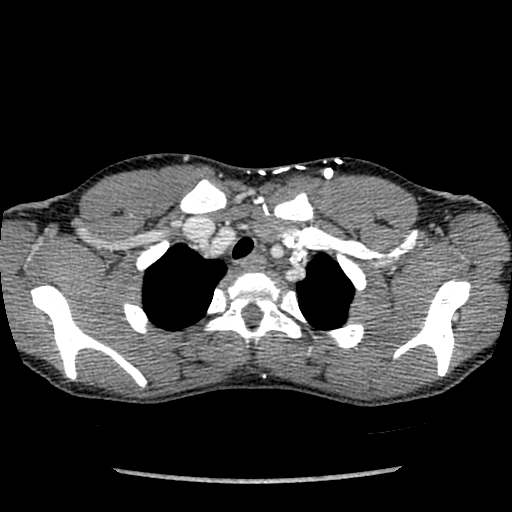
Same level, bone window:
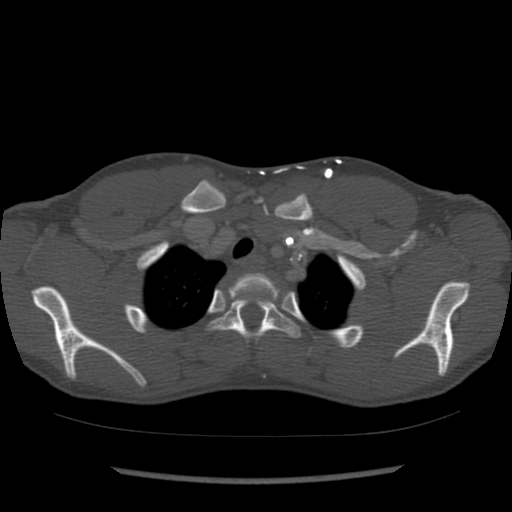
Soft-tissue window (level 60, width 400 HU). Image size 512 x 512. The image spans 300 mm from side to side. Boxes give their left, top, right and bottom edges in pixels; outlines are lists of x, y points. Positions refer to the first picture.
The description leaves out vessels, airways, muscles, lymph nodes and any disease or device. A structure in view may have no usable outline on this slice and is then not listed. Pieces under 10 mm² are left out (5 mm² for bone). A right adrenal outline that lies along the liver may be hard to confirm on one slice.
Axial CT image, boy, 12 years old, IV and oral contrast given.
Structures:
[{"structure": "right lung", "location": ["outline (178, 245) (185, 246) (204, 260) (222, 262) (225, 272) (214, 286) (205, 312) (189, 325) (169, 329) (157, 325) (148, 316) (144, 305) (144, 282) (147, 270)"]},
{"structure": "spinal canal", "location": ["left=241, top=305, right=263, bottom=323"]},
{"structure": "esophagus", "location": ["left=241, top=253, right=266, bottom=272"]},
{"structure": "left lung", "location": ["outline (319, 254) (324, 254) (336, 263) (353, 288) (345, 319) (337, 327) (331, 329) (321, 329) (310, 323) (300, 308) (298, 296) (298, 285) (306, 278) (308, 266)"]},
{"structure": "bones", "location": ["outline (40, 286) (50, 286) (57, 290) (67, 302) (75, 325) (85, 335) (121, 356) (142, 375) (145, 383) (140, 385) (108, 354) (92, 347) (82, 347) (78, 350) (74, 359) (75, 376) (69, 377) (66, 374) (62, 356) (57, 348) (51, 319) (32, 300) (32, 291)", "left=124, top=304, right=146, bottom=332", "outline (164, 241) (168, 244) (166, 250) (146, 267) (139, 268) (137, 266) (138, 258) (151, 247)", "left=181, top=180, right=225, bottom=213", "outline (248, 273) (262, 273) (268, 277) (277, 289) (277, 296) (274, 298) (263, 288) (241, 290) (238, 293) (237, 296) (239, 298) (245, 298) (247, 300) (240, 312) (245, 328) (250, 334) (247, 337) (232, 329) (209, 329) (208, 325) (210, 322) (222, 314) (220, 312) (209, 311) (214, 292) (220, 290) (223, 293) (227, 309) (233, 300) (228, 290) (239, 277)", "outline (289, 292) (294, 293) (298, 308) (303, 318) (298, 319) (285, 310) (281, 311) (285, 316) (297, 325) (300, 333) (299, 336) (292, 337) (285, 332) (276, 329) (270, 329) (262, 335) (257, 335) (256, 332) (260, 326) (263, 317) (263, 312) (258, 304) (258, 301) (271, 300) (279, 308) (284, 296)", "left=274, top=194, right=311, bottom=220", "left=332, top=324, right=362, bottom=347", "outline (339, 256) (344, 257) (359, 268) (365, 277) (365, 286) (363, 288) (359, 289) (346, 274) (338, 261)", "outline (450, 281) (467, 282) (469, 284) (469, 294) (466, 300) (454, 311) (451, 318) (453, 347) (447, 370) (441, 375) (438, 373) (435, 352) (427, 344) (418, 344) (397, 356) (394, 354) (401, 346) (422, 330) (433, 299) (440, 288)"]},
{"structure": "skin surface", "location": ["outline (154, 153) (193, 154) (243, 167) (271, 167) (327, 157) (358, 158) (379, 164) (423, 186) (481, 200) (510, 226) (511, 240) (510, 299) (491, 353) (473, 372) (442, 393) (381, 406) (357, 406) (277, 389) (219, 390) (172, 401) (140, 404) (79, 397) (55, 387) (23, 360) (1, 299) (1, 216) (18, 204) (64, 193) (111, 164)"]}]